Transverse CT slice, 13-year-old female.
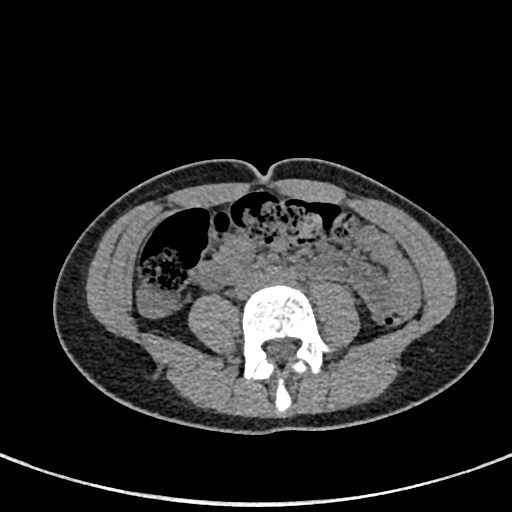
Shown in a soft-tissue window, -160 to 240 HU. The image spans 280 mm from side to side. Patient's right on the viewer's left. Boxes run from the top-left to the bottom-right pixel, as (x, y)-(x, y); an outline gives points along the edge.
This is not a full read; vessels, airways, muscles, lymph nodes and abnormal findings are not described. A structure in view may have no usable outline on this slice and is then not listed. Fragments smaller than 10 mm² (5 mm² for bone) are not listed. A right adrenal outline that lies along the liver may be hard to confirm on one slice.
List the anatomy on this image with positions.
Large intestine: outline (254, 190) (267, 190) (283, 198) (293, 196) (345, 206) (360, 221) (358, 235) (346, 250) (257, 245) (244, 237) (228, 236) (191, 273) (180, 295) (184, 304) (180, 311) (164, 318) (142, 316) (135, 300) (137, 261) (142, 244) (153, 227) (167, 215) (191, 206) (204, 207) (213, 213) (226, 210) (236, 198); outline (419, 302) (421, 302) (421, 304) (416, 313) (412, 317) (401, 323) (391, 326) (385, 326) (381, 325) (371, 318) (372, 314) (374, 313) (390, 312) (411, 306). Small intestine: outline (230, 238) (241, 238) (257, 248) (264, 248) (275, 253) (280, 256) (280, 263) (273, 271) (251, 281) (225, 287) (217, 292) (207, 291) (197, 285) (193, 277) (202, 262); outline (367, 224) (377, 226) (390, 235) (409, 260) (421, 291) (422, 296) (418, 301) (390, 309) (374, 309) (365, 303) (351, 285) (332, 279) (311, 279) (294, 266) (302, 258) (330, 252) (349, 252). Skeleton: outline (273, 286) (298, 290) (310, 305) (317, 333) (327, 348) (321, 352) (321, 363) (317, 372) (297, 356) (302, 340) (286, 334) (266, 339) (260, 345) (265, 360) (273, 366) (268, 377) (245, 377) (242, 321) (244, 310) (253, 294); (276, 380)-(290, 411); (294, 361)-(305, 371). Outer skin contour: outline (291, 158) (326, 160) (360, 172) (426, 210) (463, 242) (487, 278) (494, 307) (491, 335) (474, 365) (451, 386) (410, 409) (360, 425) (321, 431) (250, 435) (200, 429) (138, 412) (96, 388) (65, 353) (53, 316) (58, 275) (82, 232) (125, 192) (172, 168) (211, 159) (235, 159) (262, 168).